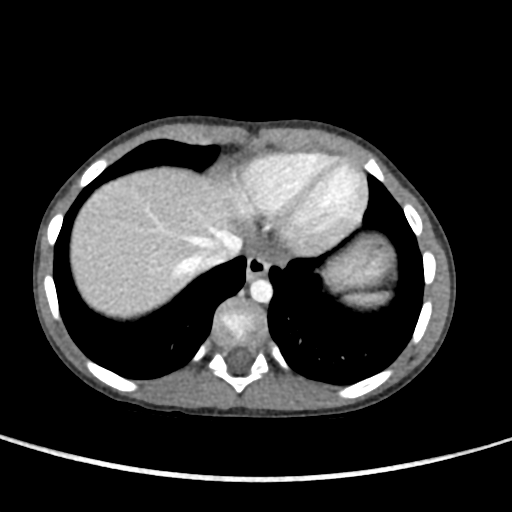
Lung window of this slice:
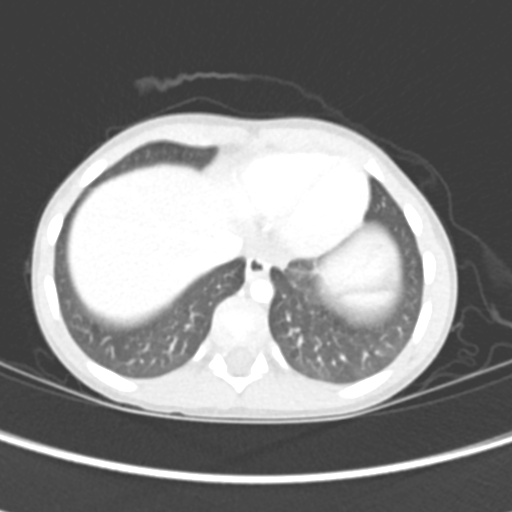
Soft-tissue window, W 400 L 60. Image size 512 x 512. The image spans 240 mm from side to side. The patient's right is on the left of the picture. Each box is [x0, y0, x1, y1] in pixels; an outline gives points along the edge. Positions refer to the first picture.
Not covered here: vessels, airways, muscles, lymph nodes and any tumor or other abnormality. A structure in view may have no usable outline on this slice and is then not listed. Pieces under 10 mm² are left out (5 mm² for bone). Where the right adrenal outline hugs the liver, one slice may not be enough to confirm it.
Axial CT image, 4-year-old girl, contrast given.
Structures:
The right lung is at outline 160,140 199,148 214,147 217,152 201,169 177,163 136,167 102,181 85,196 75,210 67,235 67,269 77,297 88,312 105,323 135,326 167,308 201,276 233,260 239,262 239,288 216,305 205,338 182,365 154,377 128,377 89,357 70,334 60,310 54,280 54,254 64,220 85,190 105,170 133,150. Liver at outline 151,168 182,168 222,182 236,215 236,226 232,230 210,227 208,231 217,241 184,235 182,237 186,241 217,253 192,255 177,262 169,279 173,293 157,307 135,317 112,317 91,307 80,293 70,255 74,223 86,201 102,186. Spinal canal: [228, 350, 249, 372]. The heart is at outline 281,153 344,156 356,161 365,175 367,202 359,224 322,253 305,256 294,252 265,218 243,218 232,204 230,180 234,170 246,161. Esophagus: outline 250,255 259,257 269,262 267,274 263,278 256,280 247,279 247,266 248,258. Left lung: outline 371,177 400,208 415,237 423,271 419,312 406,343 382,369 348,383 315,379 297,371 286,360 270,332 268,311 274,297 270,271 274,267 283,271 294,261 303,261 310,268 309,274 315,277 323,301 338,313 351,321 366,323 385,316 400,295 402,268 394,240 382,227 365,221 370,203. The stomach is at outline 367,232 385,237 393,248 395,274 392,283 348,292 331,291 322,276 322,266 356,237. The spleen is at outline 382,290 390,290 392,292 390,298 384,304 370,309 353,307 344,303 341,300 342,297 347,294. Skeleton at [44, 276, 57, 317]; [47, 214, 62, 243]; [80, 160, 106, 185]; outline 89,362 131,382 135,387 132,390 124,391 107,384 91,372 88,367; outline 217,354 220,355 224,361 226,366 225,370 227,374 233,378 247,377 252,372 251,368 256,358 260,354 265,359 267,370 262,372 258,378 246,384 240,391 237,391 230,383 222,377 216,375 214,373 215,371 209,366 211,361; [222, 314, 249, 337]; [273, 347, 286, 367]; outline 385,371 390,372 387,378 378,386 364,394 353,398 344,397 340,394 346,388; [365, 159, 383, 180]; [404, 204, 422, 234]; [414, 302, 431, 342]; [423, 252, 435, 283]. Outer skin contour at outline 181,115 325,122 365,139 402,173 440,224 455,271 455,300 449,327 433,357 416,376 389,396 350,413 322,418 258,421 196,417 120,401 89,385 61,359 42,328 34,300 34,255 44,215 66,181 106,144 147,122.